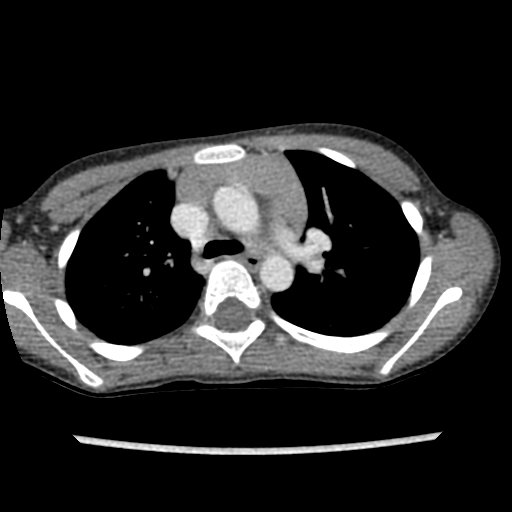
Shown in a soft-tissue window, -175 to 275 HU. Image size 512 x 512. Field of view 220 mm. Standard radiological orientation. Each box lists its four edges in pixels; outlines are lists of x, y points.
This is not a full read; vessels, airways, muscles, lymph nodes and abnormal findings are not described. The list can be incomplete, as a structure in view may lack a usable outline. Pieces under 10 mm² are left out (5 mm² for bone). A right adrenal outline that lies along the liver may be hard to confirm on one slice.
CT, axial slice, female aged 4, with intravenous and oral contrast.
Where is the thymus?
Outline (263, 152) (282, 154) (299, 180) (307, 210) (306, 220) (299, 231) (277, 213) (266, 197) (237, 184) (220, 185) (211, 201) (205, 205) (177, 199) (178, 180) (188, 166) (231, 163).
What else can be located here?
- Right lung: outline (150, 173) (162, 174) (172, 187) (168, 223) (174, 234) (189, 245) (189, 265) (203, 282) (188, 315) (178, 325) (148, 339) (115, 342) (100, 336) (76, 315) (67, 293) (68, 265) (90, 221) (133, 181)
- Spinal canal: left=215, top=297, right=249, bottom=331
- Esophagus: left=240, top=250, right=262, bottom=272
- Left lung: outline (295, 151) (317, 154) (365, 176) (395, 201) (415, 235) (418, 261) (407, 296) (397, 311) (374, 329) (353, 335) (321, 333) (284, 318) (274, 308) (273, 297) (290, 288) (301, 270) (317, 276) (326, 271) (326, 261) (334, 247) (330, 233) (310, 221) (306, 191) (289, 157)
- Bones: outline (6, 290) (17, 291) (21, 293) (28, 302) (37, 321) (55, 343) (68, 355) (100, 378) (102, 382) (95, 386) (86, 383) (80, 377) (75, 366) (46, 339) (31, 318) (21, 309) (5, 301) (3, 295); left=55, top=299, right=75, bottom=329; left=58, top=230, right=78, bottom=267; left=91, top=342, right=141, bottom=361; left=195, top=145, right=243, bottom=165; outline (256, 320) (262, 322) (264, 327) (255, 339) (244, 348) (239, 355) (237, 362) (222, 347) (200, 335) (196, 331) (196, 328) (202, 325) (208, 325) (221, 332) (243, 332) (248, 328) (251, 323); outline (228, 261) (239, 264) (249, 274) (251, 282) (256, 289) (259, 303) (252, 308) (235, 295) (228, 295) (219, 302) (215, 310) (208, 315) (204, 307) (208, 282) (218, 264); outline (274, 316) (304, 330) (325, 336) (350, 338) (377, 332) (386, 332) (386, 335) (378, 342) (366, 349) (350, 353) (337, 352) (320, 348) (296, 339) (276, 322) (273, 317); left=320, top=148, right=354, bottom=166; outline (450, 287) (458, 287) (461, 289) (462, 292) (459, 298) (445, 304) (440, 308) (417, 338) (396, 359) (389, 370) (386, 373) (382, 373) (381, 370) (386, 362) (409, 341) (424, 322) (439, 297); left=402, top=202, right=422, bottom=232; outline (427, 257) (431, 258) (430, 275) (421, 295) (416, 302) (411, 306) (410, 301) (412, 295) (412, 287) (418, 269) (423, 260)
- Skin surface: outline (299, 123) (345, 124) (389, 138) (406, 150) (444, 193) (472, 210) (488, 225) (499, 250) (497, 283) (483, 314) (454, 348) (433, 363) (377, 387) (285, 380) (223, 385) (179, 383) (112, 396) (82, 391) (37, 369) (24, 358) (1, 306) (2, 214) (63, 166) (97, 152)